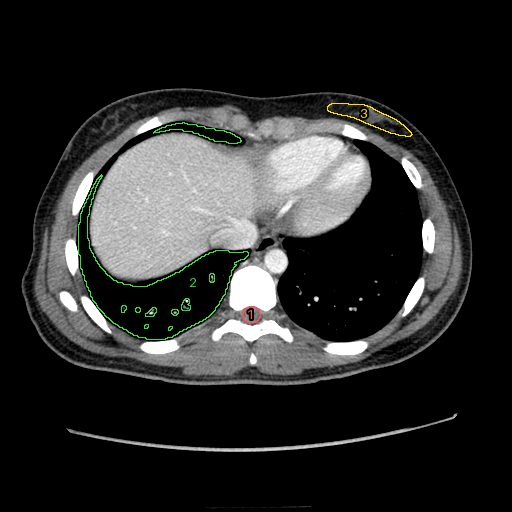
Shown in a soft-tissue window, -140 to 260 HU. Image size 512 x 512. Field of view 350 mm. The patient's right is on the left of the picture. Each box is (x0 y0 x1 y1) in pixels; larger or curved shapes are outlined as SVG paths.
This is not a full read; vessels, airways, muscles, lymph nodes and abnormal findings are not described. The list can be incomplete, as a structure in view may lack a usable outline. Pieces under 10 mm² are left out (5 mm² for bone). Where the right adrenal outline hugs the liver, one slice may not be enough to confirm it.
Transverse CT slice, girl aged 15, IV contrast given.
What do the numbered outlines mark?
1: spinal canal
2: right lung
3: left breast
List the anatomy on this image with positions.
- Spinal canal: (242 306 260 322)
- Right lung: outline M101 174L89 207L87 237L95 259L114 280L146 286L178 272L209 252H248L244 259L234 263L225 294L208 317L172 337L146 339L119 327L97 307L80 268L78 224L82 207Z with a hole M186 298L190 308L183 310L181 305Z with a hole M153 307L156 309L154 314L146 316Z; outline M182 122L188 124H196L198 126H204L206 128H214L216 130H224L239 137L241 141L237 143L214 141L197 133H193L191 131H183L181 129H170L153 133L155 130L166 125Z
- Left lung: outline M360 140L372 144L394 160L415 189L421 217V258L413 284L386 323L360 337L327 339L297 323L286 312L278 283L290 265L286 239L311 240L343 229L354 219L371 193L372 165L355 142Z with a hole M298 246L308 249L311 255L297 252L294 249Z with a hole M314 292L320 297L318 302L311 299Z with a hole M349 305H355L358 310L349 312Z
- Heart: outline M307 136H330L357 148L367 162L369 184L362 200L345 220L323 231L297 234L273 226L261 214L257 199V172L260 160L270 148Z
- Esophagus: outline M267 235H271L275 238V244L260 253L254 254L253 248L256 243L262 237Z
- Right breast: outline M132 102L138 103L140 105L139 110L133 116L91 147L87 148L85 146V137L89 128L92 125L101 121L107 115L123 104Z
- Left breast: outline M331 103L364 104L370 106L396 119L403 124L412 134L410 136H405L390 133L353 117L330 112L327 110V106Z
- Liver: outline M167 133L193 136L222 152L249 161L255 168L256 212L251 218L224 215L230 225L214 231L209 237L208 248L179 267L151 279H124L103 265L94 248L90 232L94 201L108 172L123 154L150 138Z
- Skeleton: (60 292 76 311); (65 239 77 274); outline M90 172L93 174L91 185L89 187L83 203L78 211L74 214L72 212V203L75 193L82 180Z; outline M83 296L88 298L101 314L106 322V325L110 330L108 332L99 326L85 310L81 301V298Z; (137 117 161 132); (141 340 178 354); outline M230 319L238 320L248 325L259 324L264 320L271 319L280 327L286 328L289 331L292 339L291 341H287L277 334L269 333L264 334L250 341L244 339L242 336L234 332H226L223 333L219 339H213L212 335L214 331L221 327Z; (230 265 276 311); (250 354 256 364); (325 341 367 355); (342 125 365 139); outline M404 158L415 167L420 175V187H417L411 181L404 169L402 165V160Z; outline M420 278H422L424 281L422 292L412 308L405 315H403L402 314L404 312V304L406 298L414 284Z; (422 220 434 252)
- Outer skin contour: outline M165 88H199L242 96L288 97L310 92H338L379 102L409 121L443 162L469 225V283L449 326L426 348L398 363L299 385L171 383L82 367L54 352L32 323L22 292V279L32 251L34 216L40 198L69 141L88 118L121 98Z